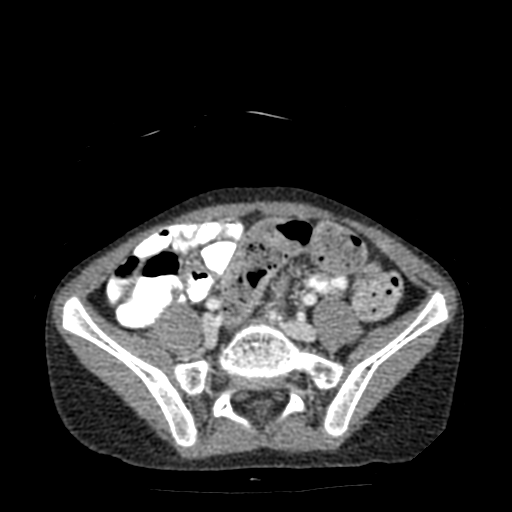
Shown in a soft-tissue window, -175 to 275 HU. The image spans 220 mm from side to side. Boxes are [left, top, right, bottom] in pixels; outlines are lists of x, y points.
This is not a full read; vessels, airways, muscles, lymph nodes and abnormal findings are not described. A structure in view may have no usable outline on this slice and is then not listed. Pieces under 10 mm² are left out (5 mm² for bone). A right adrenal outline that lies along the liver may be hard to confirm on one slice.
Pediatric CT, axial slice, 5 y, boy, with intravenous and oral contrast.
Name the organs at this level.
Large intestine and small intestine.
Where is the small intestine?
Outline 231,216 237,218 245,230 213,289 197,303 177,301 186,288 180,251 173,247 162,247 148,254 137,255 133,252 137,245 165,226 218,221; [303, 273, 349, 293].
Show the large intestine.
Outline 164,249 179,254 183,289 151,327 136,329 118,323 110,316 105,303 104,287 108,276 130,256 148,256; outline 274,217 330,221 346,226 363,240 367,256 351,273 335,273 318,267 309,253 297,254 271,278 256,308 237,327 226,329 222,320 220,280 249,229 260,220; [350, 262, 403, 322].
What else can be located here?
- Bones: outline 72,297 78,299 91,320 108,337 166,376 192,417 196,433 195,441 191,445 184,446 176,441 161,407 136,373 103,348 63,327 63,308; [175, 360, 208, 393]; [213, 392, 248, 426]; outline 262,324 278,331 300,352 316,355 341,366 343,369 335,385 327,388 319,387 303,368 294,368 284,374 271,377 250,378 230,373 225,369 220,362 224,350 246,328; [283, 393, 303, 416]; outline 436,292 443,296 447,317 409,340 381,362 361,393 346,429 339,435 328,433 324,426 328,408 351,371 403,332 417,318
- Skin surface: outline 244,186 300,188 345,204 429,254 454,280 463,307 463,339 453,402 440,432 411,457 394,463 340,469 168,471 133,465 94,451 77,439 60,418 50,391 44,349 46,311 59,282 86,257 177,203 210,190